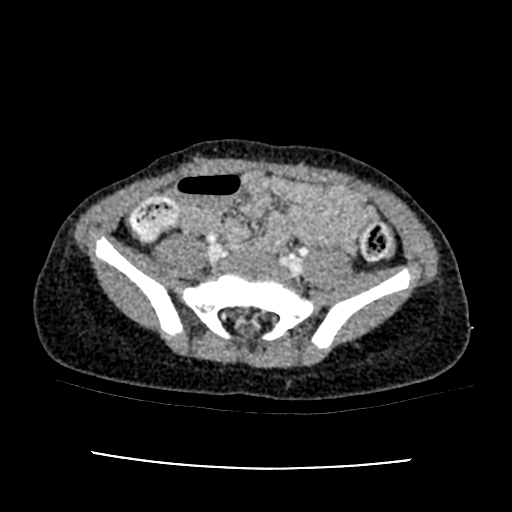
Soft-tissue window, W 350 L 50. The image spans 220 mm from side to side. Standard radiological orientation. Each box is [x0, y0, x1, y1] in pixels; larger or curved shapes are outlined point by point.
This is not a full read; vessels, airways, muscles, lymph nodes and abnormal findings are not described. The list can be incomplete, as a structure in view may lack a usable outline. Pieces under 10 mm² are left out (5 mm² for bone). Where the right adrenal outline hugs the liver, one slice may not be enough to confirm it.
Pediatric CT, axial slice, 3 y, boy, with intravenous contrast.
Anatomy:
| Organ or tissue | Where |
|---|---|
| Small bowel | outline 230,168 251,168 285,178 342,184 371,202 381,217 367,222 359,230 356,257 339,249 304,245 293,238 275,253 248,241 227,242 215,232 198,234 184,229 182,204 175,196 165,193 167,187 182,176; area 23.5 cm² |
| Large bowel | outline 154,195 170,196 177,200 182,210 181,222 179,226 174,229 164,230 155,240 143,242 133,237 128,231 126,226 126,214 133,205; outline 373,221 385,222 391,228 395,239 395,252 391,257 370,262 365,260 361,254 360,233 367,224; area 6.0 cm² |
| Bone | outline 103,237 135,268 164,288 181,324 180,331 170,334 163,330 154,307 141,288 122,271 97,256 96,244 97,241; outline 224,275 236,276 253,283 280,284 301,300 311,303 313,308 306,317 280,336 266,339 264,336 270,333 280,320 277,313 254,305 225,306 216,314 221,327 228,335 226,338 223,337 210,329 199,317 183,298 183,292 187,288 196,288 203,283 216,281; outline 404,269 407,270 410,277 407,287 374,299 355,311 341,325 328,346 320,348 312,341 314,334 336,304 379,285 |
| Body surface (skin) | outline 217,139 248,139 338,150 371,165 401,186 440,228 457,262 467,300 470,329 467,344 455,363 440,375 416,385 366,396 298,403 144,389 83,375 56,362 38,337 33,297 40,270 63,222 83,200 101,188 162,156 |